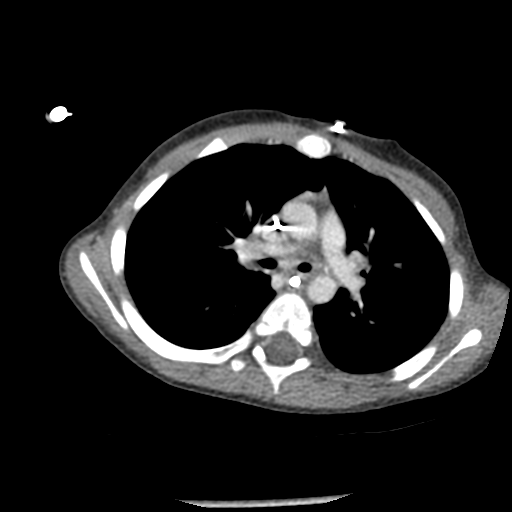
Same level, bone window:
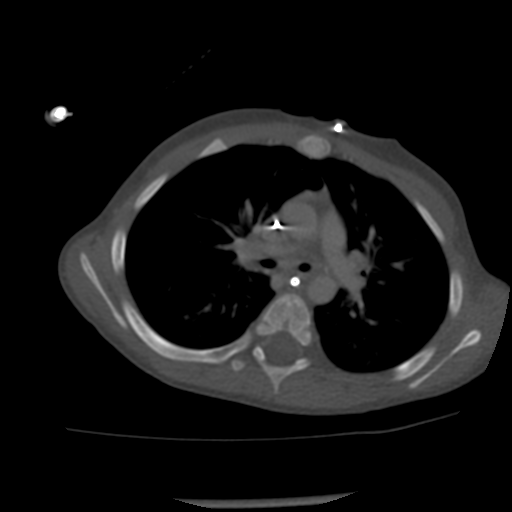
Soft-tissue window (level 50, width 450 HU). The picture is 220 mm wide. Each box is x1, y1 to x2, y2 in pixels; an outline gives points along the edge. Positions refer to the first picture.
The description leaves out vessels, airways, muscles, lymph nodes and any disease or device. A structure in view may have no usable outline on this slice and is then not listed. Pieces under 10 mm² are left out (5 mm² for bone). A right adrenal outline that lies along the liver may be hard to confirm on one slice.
Axial CT, 2-year-old boy, with intravenous and oral contrast.
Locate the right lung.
Outline [239, 144, 288, 146, 291, 149, 291, 196, 263, 220, 262, 210, 254, 223, 254, 209, 247, 198, 238, 215, 247, 223, 249, 230, 237, 235, 223, 224, 233, 240, 216, 246, 232, 251, 235, 255, 233, 262, 241, 268, 267, 276, 274, 294, 237, 338, 216, 347, 186, 347, 161, 335, 138, 308, 126, 280, 128, 233, 139, 212, 170, 179, 193, 162].
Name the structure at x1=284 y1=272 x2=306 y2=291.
Esophagus.
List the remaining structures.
- Spinal canal: x1=262 y1=331 x2=302 y2=365
- Thymus: x1=296 y1=188 x2=329 y2=212
- Left lung: outline [302, 156, 311, 160, 329, 157, 344, 160, 391, 183, 416, 210, 443, 252, 449, 274, 445, 316, 419, 350, 392, 367, 381, 371, 346, 371, 335, 365, 322, 348, 314, 321, 317, 306, 328, 303, 343, 289, 347, 299, 357, 305, 359, 313, 364, 313, 362, 289, 373, 267, 370, 248, 376, 230, 373, 226, 369, 228, 362, 250, 349, 250, 344, 221, 327, 186, 324, 184, 317, 190, 301, 189]
- Skeleton: outline [82, 252, 87, 256, 106, 295, 117, 312, 125, 321, 127, 325, 126, 328, 122, 327, 116, 320, 106, 301, 83, 270, 80, 262, 80, 254]; x1=110 y1=228 x2=125 y2=273; outline [124, 300, 131, 305, 143, 321, 156, 334, 180, 348, 189, 350, 210, 350, 229, 346, 248, 332, 250, 338, 243, 349, 219, 363, 170, 359, 150, 348, 133, 330, 128, 323, 122, 307, 122, 302]; outline [162, 174, 167, 174, 165, 180, 154, 193, 141, 206, 136, 209, 134, 207, 134, 203, 137, 197, 152, 181]; x1=198 y1=138 x2=226 y2=156; x1=232 y1=360 x2=243 y2=370; outline [256, 346, 259, 346, 262, 349, 265, 356, 264, 362, 268, 366, 288, 367, 300, 358, 305, 358, 309, 363, 303, 369, 294, 371, 285, 376, 279, 382, 277, 391, 275, 392, 274, 385, 270, 377, 264, 371, 262, 366, 253, 354, 253, 350]; x1=256 y1=294 x2=311 y2=345; x1=298 y1=135 x2=329 y2=156; outline [430, 347, 435, 348, 435, 350, 430, 359, 419, 370, 403, 379, 394, 379, 396, 373, 395, 369, 398, 366]; outline [472, 329, 476, 329, 481, 333, 481, 337, 476, 344, 460, 349, 445, 360, 435, 371, 417, 386, 413, 388, 409, 387, 409, 384, 427, 373, 445, 358, 460, 342, 462, 338]; outline [415, 201, 421, 204, 428, 211, 440, 228, 444, 237, 444, 240, 442, 242, 419, 211]; x1=450 y1=271 x2=463 y2=316
- Outer skin contour: outline [242, 109, 267, 109, 335, 121, 389, 140, 428, 166, 448, 185, 461, 207, 480, 261, 510, 294, 491, 354, 475, 376, 443, 393, 370, 411, 329, 415, 281, 412, 171, 385, 126, 357, 79, 311, 68, 296, 60, 276, 61, 257, 70, 240, 100, 213, 136, 168, 168, 138, 207, 117]